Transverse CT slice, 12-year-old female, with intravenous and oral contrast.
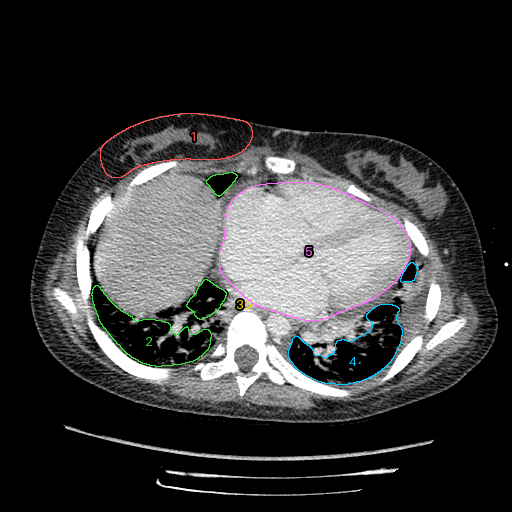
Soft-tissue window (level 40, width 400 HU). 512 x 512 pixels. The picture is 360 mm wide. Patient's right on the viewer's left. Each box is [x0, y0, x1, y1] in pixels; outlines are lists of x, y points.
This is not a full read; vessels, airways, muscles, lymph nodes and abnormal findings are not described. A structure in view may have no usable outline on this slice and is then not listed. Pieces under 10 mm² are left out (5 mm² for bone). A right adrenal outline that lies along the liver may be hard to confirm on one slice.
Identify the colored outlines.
1: right breast
2: right lung
3: esophagus
4: left lung
5: heart
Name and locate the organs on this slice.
Vertebral canal: [234, 344, 258, 368]. Right lung at outline 95,285 98,285 118,308 136,321 155,319 168,322 171,332 175,334 186,326 192,334 208,329 211,333 208,349 197,359 181,364 155,366 138,361 127,354 100,323 91,295; [186, 279, 226, 319]; [206, 172, 237, 196]. Left lung at outline 379,304 392,304 399,308 396,318 402,335 391,361 374,375 348,384 324,383 305,375 290,361 288,349 294,336 309,345 316,355 326,357 334,351 337,340 350,341 368,332 372,323 366,318 366,314; [400, 262, 418, 282]. The heart is at outline 278,182 328,186 392,216 410,243 410,254 400,275 374,298 313,321 265,309 244,297 222,275 219,266 227,209 231,200 243,190. Esophagus at [235, 300, 250, 308]. Right breast: outline 180,113 246,121 251,126 251,140 241,152 226,158 158,161 136,167 121,177 111,177 105,173 100,148 107,140 145,120. The left breast is at outline 326,133 388,138 426,155 451,178 461,194 465,210 461,226 454,234 441,233 407,208 323,167 314,155 314,146 316,140. Liver: outline 169,173 194,176 212,192 219,216 217,244 206,272 187,297 157,313 133,313 118,305 106,292 95,265 96,246 116,205 137,187. The bone is at outline 57,289 64,292 71,299 75,306 74,313 67,309 57,298 55,295; [76, 247, 90, 300]; outline 108,196 113,204 113,207 108,213 109,214 104,216 101,223 96,229 94,231 90,231 87,233 86,232 88,229 88,223 92,210 104,198; outline 89,319 109,338 123,354 144,366 167,370 167,376 158,380 142,378 131,374 120,367 105,353 97,342 90,329 88,323; outline 169,162 175,162 175,165 140,184 135,183 130,185 136,176 145,169 158,164; outline 241,312 257,317 265,329 264,344 273,346 294,369 315,382 343,390 347,394 342,396 319,394 298,387 283,376 283,382 277,383 270,378 267,372 263,371 246,388 243,395 240,395 236,377 248,378 257,374 253,369 259,354 247,343 237,347 234,351 234,361 238,367 234,372 226,372 211,379 202,379 201,369 195,368 199,364 205,366 220,362 226,356 228,329 234,317 with a hole 267,354 271,362 283,374 282,377 268,365 265,358; [214, 345, 223, 355]; [267, 158, 294, 173]; [348, 185, 369, 200]; outline 418,336 421,337 422,342 420,348 414,354 413,357 399,371 391,377 384,379 402,350 415,337; outline 406,221 413,224 423,236 428,247 428,252 426,254 423,254 418,249 408,235 404,225; [426, 284, 441, 319]; outline 462,319 464,320 462,326 452,335 430,349 426,347 426,345 436,335 442,326 450,322. Body surface (skin): outline 184,112 217,114 292,130 381,136 411,146 433,160 448,174 463,196 481,243 485,281 497,317 495,337 484,357 456,383 435,395 381,415 335,425 254,421 150,407 109,393 69,371 43,342 30,303 32,272 48,219 70,178 103,143 144,120.